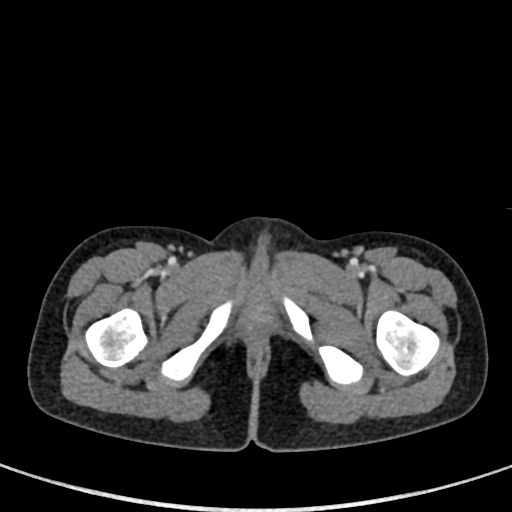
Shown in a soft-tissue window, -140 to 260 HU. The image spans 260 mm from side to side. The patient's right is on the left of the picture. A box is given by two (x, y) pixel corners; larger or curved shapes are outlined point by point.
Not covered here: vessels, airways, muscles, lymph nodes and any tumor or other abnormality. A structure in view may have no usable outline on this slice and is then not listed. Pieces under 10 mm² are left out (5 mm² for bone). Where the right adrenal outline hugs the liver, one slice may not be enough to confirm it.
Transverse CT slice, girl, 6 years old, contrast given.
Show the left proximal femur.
Outline (390, 311) (398, 312) (414, 323) (428, 328) (436, 337) (436, 348) (428, 361) (411, 374) (397, 371) (385, 358) (377, 344) (377, 329) (380, 317).
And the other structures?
Right proximal femur: outline (125, 309) (134, 311) (138, 315) (146, 338) (145, 343) (129, 360) (114, 366) (104, 365) (93, 355) (86, 340) (86, 332) (96, 322)
Other bones: outline (224, 304) (229, 306) (227, 320) (221, 331) (202, 351) (190, 373) (181, 379) (173, 379) (165, 375) (162, 370) (163, 364) (181, 350) (195, 343) (203, 334) (213, 312); outline (287, 300) (294, 303) (306, 316) (310, 330) (310, 335) (308, 337) (302, 335) (295, 329) (286, 310) (285, 302); outline (324, 346) (334, 347) (354, 360) (361, 368) (360, 377) (357, 380) (350, 383) (340, 383) (335, 381) (330, 376) (320, 353) (320, 350)
Skin surface: outline (257, 216) (286, 220) (323, 238) (358, 232) (398, 232) (422, 238) (444, 250) (468, 278) (483, 316) (487, 377) (475, 405) (450, 423) (406, 437) (357, 447) (298, 453) (256, 448) (232, 452) (192, 451) (147, 445) (70, 425) (40, 409) (28, 386) (28, 354) (32, 335) (53, 276) (82, 241) (97, 232) (118, 226) (163, 226) (210, 235) (238, 220)